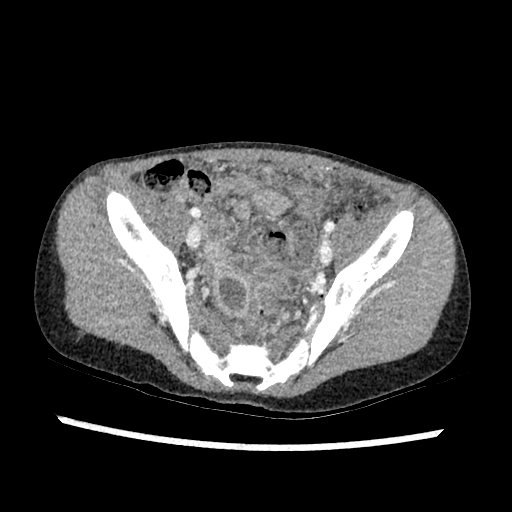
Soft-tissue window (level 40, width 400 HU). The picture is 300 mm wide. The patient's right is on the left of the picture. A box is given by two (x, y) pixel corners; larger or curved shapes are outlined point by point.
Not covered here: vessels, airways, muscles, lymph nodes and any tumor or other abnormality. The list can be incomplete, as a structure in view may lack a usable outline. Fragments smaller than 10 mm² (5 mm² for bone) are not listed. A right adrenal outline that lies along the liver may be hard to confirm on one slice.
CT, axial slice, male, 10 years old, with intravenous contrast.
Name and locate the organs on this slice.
| Organ or tissue | Where |
|---|---|
| Small bowel | outline (214, 218) (220, 223) (221, 240) (235, 255) (250, 253) (260, 232) (269, 226) (287, 227) (300, 220) (313, 223) (317, 229) (317, 256) (313, 271) (302, 279) (290, 277) (289, 292) (284, 297) (276, 296) (276, 287) (271, 281) (255, 282) (250, 287) (245, 315) (236, 317) (222, 313) (214, 302) (214, 276) (205, 247) (205, 235); outline (231, 177) (253, 178) (263, 187) (275, 190) (290, 199) (291, 196) (288, 186) (291, 182) (298, 180) (311, 188) (311, 195) (298, 201) (279, 215) (271, 215) (257, 207) (251, 206) (249, 215) (245, 219) (240, 220) (234, 212) (234, 206) (243, 197) (236, 193) (219, 195) (216, 192) (216, 180) (218, 178) |
| Large bowel | (140, 158)-(214, 199); (252, 282)-(274, 307); (295, 199)-(324, 217); (349, 194)-(366, 212) |
| Rectum | (254, 306)-(265, 326) |
| Bone | outline (113, 191) (129, 200) (146, 227) (176, 259) (186, 287) (187, 341) (189, 343) (196, 332) (220, 360) (230, 353) (232, 346) (251, 345) (263, 347) (274, 366) (286, 359) (301, 340) (309, 346) (323, 317) (324, 300) (334, 280) (373, 244) (401, 211) (411, 212) (412, 230) (397, 261) (365, 291) (346, 321) (310, 364) (306, 362) (285, 381) (263, 390) (257, 388) (263, 381) (261, 376) (236, 372) (229, 374) (233, 384) (227, 386) (216, 377) (206, 375) (190, 350) (183, 348) (152, 284) (115, 236) (106, 204); (306, 314)-(315, 329) |
| Body surface (skin) | outline (241, 140) (296, 144) (346, 156) (414, 182) (442, 205) (463, 247) (471, 299) (465, 337) (444, 368) (420, 383) (356, 405) (319, 413) (286, 414) (171, 395) (71, 361) (52, 347) (36, 316) (34, 277) (48, 218) (68, 184) (83, 170) (103, 160) (194, 144) |